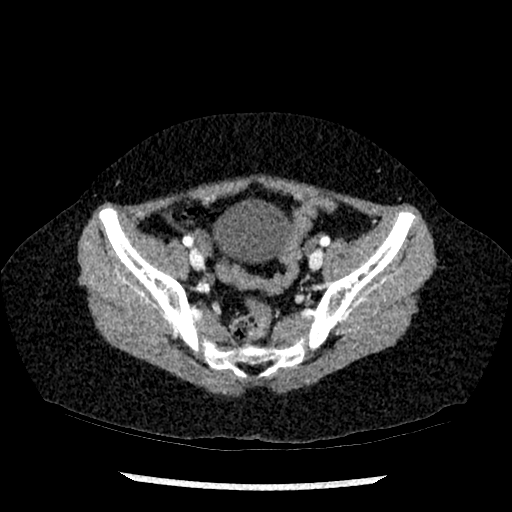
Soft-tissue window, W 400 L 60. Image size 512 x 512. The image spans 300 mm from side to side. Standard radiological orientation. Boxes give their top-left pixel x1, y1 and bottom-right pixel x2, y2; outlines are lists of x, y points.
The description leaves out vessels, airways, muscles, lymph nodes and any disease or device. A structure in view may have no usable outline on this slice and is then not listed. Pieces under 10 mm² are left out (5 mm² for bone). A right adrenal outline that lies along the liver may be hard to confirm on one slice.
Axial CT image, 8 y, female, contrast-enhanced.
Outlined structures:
| Label | Position |
|---|---|
| Large intestine | x1=178 y1=204 x2=216 y2=227; outline [309, 194, 335, 199, 340, 205, 333, 213, 326, 213, 320, 208, 316, 210, 313, 229, 301, 242, 305, 255, 300, 262, 299, 275, 284, 292, 266, 296, 252, 290, 234, 289, 216, 279, 212, 267, 221, 256, 235, 261, 258, 276, 265, 277, 282, 273, 284, 268, 277, 257, 288, 246, 292, 233, 288, 210]; x1=243 y1=296 x2=272 y2=328 |
| Urinary bladder | outline [252, 198, 262, 199, 275, 205, 290, 225, 289, 239, 283, 250, 275, 257, 260, 263, 247, 263, 227, 255, 216, 245, 212, 236, 214, 221, 228, 207, 235, 202] |
| Rectum | x1=230 y1=315 x2=263 y2=342 |
| Gonads (ovaries) | x1=193 y1=228 x2=213 y2=258; x1=303 y1=231 x2=323 y2=255 |
| Skeleton | outline [106, 208, 110, 208, 116, 213, 123, 233, 139, 255, 150, 265, 173, 278, 182, 287, 197, 335, 196, 349, 192, 348, 180, 334, 174, 331, 157, 300, 114, 251, 100, 218, 100, 213]; outline [205, 342, 211, 343, 217, 350, 221, 352, 229, 352, 230, 354, 227, 358, 228, 361, 234, 367, 242, 372, 243, 375, 241, 376, 236, 374, 230, 368, 217, 369, 211, 366, 207, 361, 204, 353]; x1=241 y1=347 x2=267 y2=355; outline [300, 341, 302, 342, 303, 356, 298, 363, 294, 365, 279, 367, 267, 375, 264, 374, 278, 360, 273, 354, 273, 351, 289, 348]; outline [401, 212, 409, 212, 414, 218, 400, 248, 387, 265, 358, 291, 323, 341, 316, 347, 312, 347, 309, 338, 314, 322, 314, 311, 328, 285, 349, 275, 365, 263, 384, 242] |
| Outer skin contour | outline [255, 111, 310, 114, 359, 132, 408, 168, 450, 213, 510, 254, 510, 298, 485, 367, 462, 401, 426, 419, 400, 427, 316, 443, 282, 444, 233, 439, 183, 440, 151, 435, 79, 415, 56, 405, 41, 393, 12, 332, 1, 297, 1, 267, 28, 237, 72, 204, 105, 168, 148, 136, 199, 116] |